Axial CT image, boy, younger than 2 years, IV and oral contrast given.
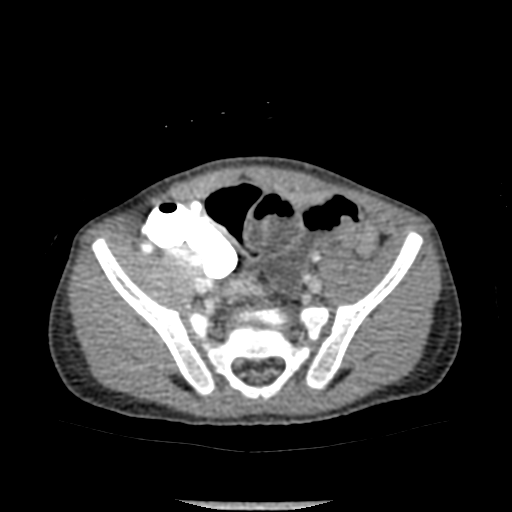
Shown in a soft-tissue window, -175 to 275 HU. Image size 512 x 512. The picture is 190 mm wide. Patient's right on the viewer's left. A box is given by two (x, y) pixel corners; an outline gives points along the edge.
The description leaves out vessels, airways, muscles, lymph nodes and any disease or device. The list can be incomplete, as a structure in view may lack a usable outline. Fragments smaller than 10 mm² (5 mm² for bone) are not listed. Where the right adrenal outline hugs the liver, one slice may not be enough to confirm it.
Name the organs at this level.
Small bowel and large bowel.
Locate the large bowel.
Outline (237, 181) (251, 181) (264, 189) (263, 195) (253, 205) (247, 219) (247, 237) (257, 254) (257, 271) (255, 273) (244, 270) (242, 255) (202, 209) (202, 200) (208, 192).
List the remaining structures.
Small bowel: outline (168, 199) (190, 199) (198, 203) (202, 215) (229, 242) (237, 254) (237, 265) (232, 272) (220, 279) (210, 279) (204, 274) (198, 254) (186, 247) (177, 246) (158, 252) (147, 252) (142, 249) (139, 236) (145, 215) (153, 206); outline (276, 189) (327, 191) (352, 198) (377, 225) (381, 234) (378, 249) (363, 258) (338, 249) (330, 250) (316, 260) (296, 295) (277, 292) (265, 279) (261, 270) (262, 252) (249, 236) (249, 221) (254, 208) (267, 192)
Bone: outline (99, 238) (105, 241) (117, 263) (137, 287) (161, 306) (178, 313) (189, 341) (211, 375) (213, 389) (208, 394) (199, 392) (185, 378) (160, 335) (112, 285) (92, 248); (189, 313)-(207, 337); outline (248, 327) (254, 330) (275, 330) (295, 349) (308, 349) (307, 356) (299, 366) (275, 393) (266, 398) (261, 395) (254, 398) (249, 397) (234, 388) (227, 378) (216, 370) (203, 345) (216, 348) (223, 345) (233, 331) with a hole (269, 355) (280, 356) (286, 362) (286, 369) (269, 386) (262, 388) (247, 386) (231, 372) (230, 364) (235, 357) (265, 357); (255, 310)-(281, 324); (300, 307)-(329, 340); outline (410, 232) (415, 232) (422, 239) (410, 266) (393, 289) (357, 327) (333, 375) (322, 387) (311, 387) (307, 383) (308, 372) (323, 342) (332, 332) (338, 308) (355, 304) (382, 281) (393, 266)
Body surface (skin): outline (240, 157) (279, 157) (307, 162) (399, 200) (429, 219) (449, 262) (461, 316) (457, 352) (437, 384) (418, 395) (332, 419) (267, 426) (200, 426) (137, 418) (92, 405) (67, 387) (52, 360) (48, 324) (54, 293) (79, 230) (94, 217) (168, 176) (208, 162)